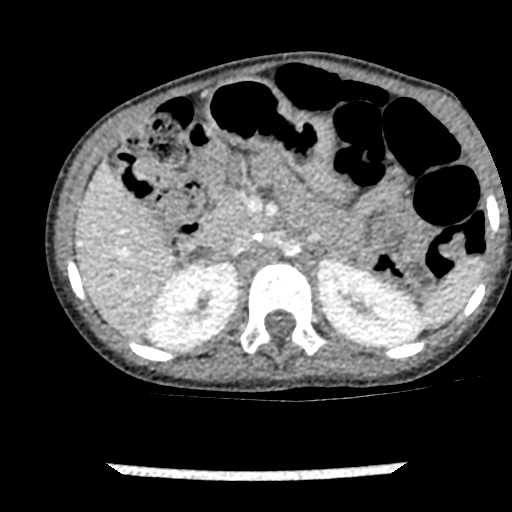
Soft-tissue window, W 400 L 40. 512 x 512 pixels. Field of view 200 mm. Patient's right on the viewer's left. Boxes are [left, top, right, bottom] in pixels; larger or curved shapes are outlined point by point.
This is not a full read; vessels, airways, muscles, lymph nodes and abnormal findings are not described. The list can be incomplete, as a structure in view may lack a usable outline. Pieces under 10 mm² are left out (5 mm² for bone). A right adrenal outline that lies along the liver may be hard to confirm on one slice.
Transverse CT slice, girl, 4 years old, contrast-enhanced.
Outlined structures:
| Structure | Location |
|---|---|
| Spinal canal | [265, 310, 294, 335] |
| Liver | outline 103,161 127,198 156,225 172,264 172,271 137,337 116,329 97,310 88,295 76,259 76,231 82,201 |
| Spleen | outline 473,257 480,258 483,262 483,267 479,280 470,295 455,314 444,323 434,328 425,327 422,310 427,300 462,261 |
| Stomach | outline 244,76 261,78 275,88 291,108 318,115 329,123 334,137 329,165 352,187 354,198 349,203 338,205 317,194 275,151 238,145 222,137 212,127 204,111 208,94 218,83 |
| Pancreas | outline 230,192 233,192 239,198 249,212 269,216 271,219 269,227 261,231 243,235 226,243 218,243 201,238 199,233 206,216 |
| Duodenum | [181, 239, 222, 264] |
| Small intestine | outline 221,142 241,154 264,152 276,156 315,195 342,207 355,204 392,171 400,172 409,185 413,214 434,229 421,256 423,266 434,282 430,294 418,302 405,291 332,256 313,229 280,223 281,204 276,195 265,187 240,183 217,203 210,204 207,200 207,176 197,163 196,155 216,152 |
| Large intestine | outline 178,95 191,100 195,115 213,132 217,148 201,150 194,156 206,179 200,226 194,236 181,244 179,256 174,259 155,220 121,187 112,159 126,134 149,110; outline 289,60 348,74 394,94 409,94 426,105 459,139 463,158 481,182 480,203 486,222 485,253 465,257 446,276 435,278 424,264 424,253 437,229 415,214 411,179 394,163 389,164 382,181 367,188 357,187 335,172 331,157 337,137 330,121 321,114 293,107 274,85 274,69 |
| Right kidney | outline 218,263 231,264 237,275 237,298 226,325 209,339 185,349 167,349 154,344 147,336 148,322 170,278 190,265 205,267 |
| Left kidney | outline 328,259 360,270 406,294 421,317 418,335 401,345 373,346 350,339 335,329 324,313 318,284 318,267 |
| Bones | [68, 262, 83, 298]; [130, 342, 172, 361]; outline 280,263 295,268 309,285 312,314 310,325 316,335 324,341 311,354 293,341 292,333 296,319 290,311 283,308 273,309 264,316 263,324 269,337 266,342 261,343 252,353 246,351 242,345 240,338 248,324 249,294 254,277 267,265; [386, 342, 423, 358]; [464, 284, 484, 315]; [487, 196, 499, 230] |
| Skin surface | outline 316,55 352,58 434,84 459,103 479,134 510,203 507,208 511,240 511,272 507,284 510,284 510,289 484,326 461,351 433,372 402,384 365,389 226,393 157,385 121,371 93,349 72,324 55,293 48,271 45,247 48,206 56,179 69,153 86,131 115,107 190,74 250,58 297,59 |